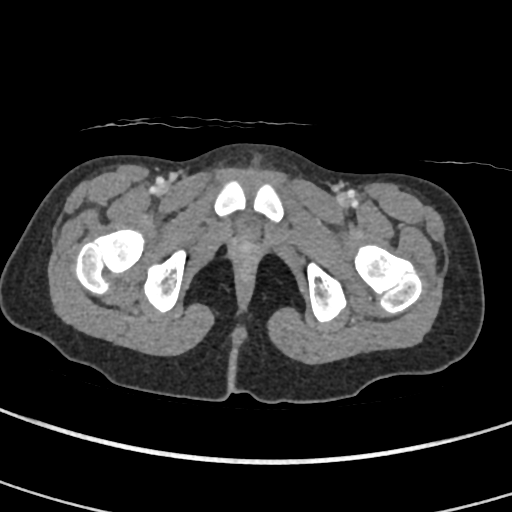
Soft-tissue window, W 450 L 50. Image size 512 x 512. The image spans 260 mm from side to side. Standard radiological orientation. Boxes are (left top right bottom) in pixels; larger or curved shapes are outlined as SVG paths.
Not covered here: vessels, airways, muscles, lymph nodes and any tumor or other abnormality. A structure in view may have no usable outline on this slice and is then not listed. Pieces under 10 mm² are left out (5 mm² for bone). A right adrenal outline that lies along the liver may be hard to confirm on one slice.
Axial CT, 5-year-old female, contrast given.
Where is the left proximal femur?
Outline M363 245L377 246L395 256L408 260L413 265L421 282V294L411 305L396 313H390L381 306L379 295L361 278L354 264L356 252Z.
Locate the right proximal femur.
Outline M124 228L135 229L143 234V252L140 258L125 271H112L104 267L101 270V277L108 284V289L103 294L94 293L87 289L76 276L78 253L90 241Z.
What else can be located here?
Rectum: (234 256 256 281)
Urinary bladder: (236 213 261 236)
Other bones: (144 250 185 312); (214 181 245 215); (254 184 283 221); (307 263 346 322)
Skin surface: outline M238 142L280 146L338 171L415 176L447 192L469 224L481 267L483 320L470 349L440 371L383 379L337 401L274 404L244 396L200 401L117 385L1 318V264L41 201L70 170L86 161L112 155L186 159Z